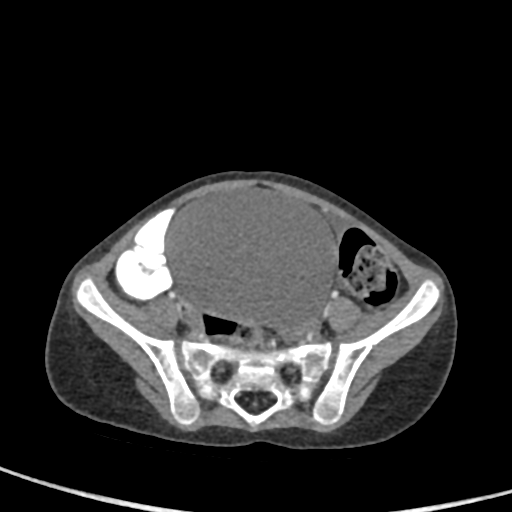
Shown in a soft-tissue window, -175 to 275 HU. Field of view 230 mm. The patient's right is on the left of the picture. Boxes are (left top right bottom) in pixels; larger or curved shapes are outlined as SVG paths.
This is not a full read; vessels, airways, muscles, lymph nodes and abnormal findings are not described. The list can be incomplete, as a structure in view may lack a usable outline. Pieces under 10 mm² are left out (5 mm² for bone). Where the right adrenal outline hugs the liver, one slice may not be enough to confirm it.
Axial CT image, girl aged 3.
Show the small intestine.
Outline M169 207H174L175 210L165 229L164 254L171 285L151 299L133 302L118 290L114 279V264L139 228L152 216Z; 7.4 cm².
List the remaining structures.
Urinary bladder: outline M240 187L275 190L307 203L319 213L333 234L335 263L329 291L315 318L298 329L283 330L203 309L183 295L172 276L166 253V235L176 213L199 196Z; 39.0 cm²
Large intestine: (200 311 265 347); outline M349 226H358L366 231L385 250L397 270L398 290L392 300L381 307H366L345 291L337 281L338 239L341 231Z; 10.9 cm²
Bones: outline M85 280L92 282L105 302L128 324L146 336L169 340L173 344L177 367L198 404V413L193 421L183 423L174 415L162 378L144 349L124 331L89 311L79 301L78 290Z; outline M186 342L209 343L228 350L264 354L286 352L308 344H328L330 352L324 370L305 399L278 409L254 423L234 409L211 402L203 396L201 386L192 378L186 366L182 350Z with a hole M220 359H227L236 366L234 377L224 386H217L209 376L212 365Z with a hole M286 363L296 365L302 374L301 381L292 388L286 386L278 374Z with a hole M259 387L271 391L276 402L264 412L251 415L237 404L235 397L242 390Z; outline M427 281L431 282L438 291L437 299L431 308L416 321L392 332L373 345L349 384L343 409L338 417L328 423L317 420L314 416L316 404L330 380L340 347L343 344L362 340L390 322Z
Skin surface: outline M242 170L290 174L334 192L428 256L445 275L453 293L457 322L451 368L433 404L405 430L379 443L351 449L295 450L264 444L206 447L157 439L100 423L68 407L54 392L46 371V339L58 294L73 266L102 239L167 192L202 176Z